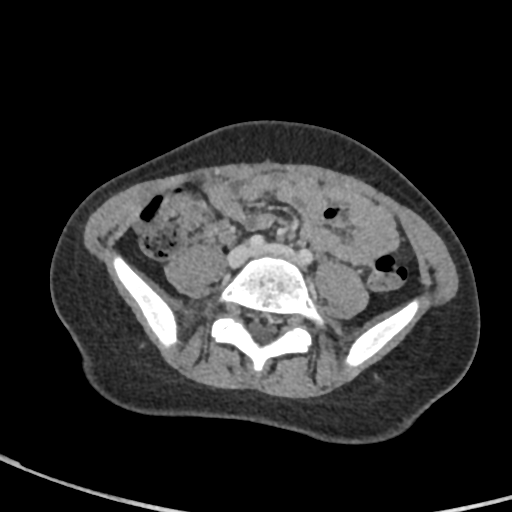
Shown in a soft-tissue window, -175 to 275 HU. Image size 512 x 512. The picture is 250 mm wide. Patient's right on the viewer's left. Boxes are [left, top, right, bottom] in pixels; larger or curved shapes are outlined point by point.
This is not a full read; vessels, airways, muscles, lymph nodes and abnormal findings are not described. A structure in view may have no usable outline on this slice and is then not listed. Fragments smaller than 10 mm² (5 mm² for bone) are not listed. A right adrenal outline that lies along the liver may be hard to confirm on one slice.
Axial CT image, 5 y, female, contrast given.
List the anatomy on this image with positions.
| Label | Position |
|---|---|
| Large bowel | outline 182,184 191,187 197,197 199,226 189,232 185,247 177,254 166,260 153,259 141,250 133,219 148,199; [367, 255, 408, 292] |
| Small bowel | outline 262,171 304,174 320,183 351,189 372,199 391,214 399,244 366,266 352,266 329,252 314,249 302,238 300,214 293,206 280,201 274,192 252,200 237,200 247,212 272,214 274,219 266,228 247,230 240,222 217,210 212,220 202,221 200,201 209,202 204,183 214,178 226,179 |
| Bone | outline 116,258 120,258 167,305 175,322 175,341 173,343 166,346 149,325 140,306 118,277 114,267 114,260; outline 220,318 231,318 241,324 253,342 260,348 271,344 288,331 298,327 309,334 311,342 307,346 306,351 287,352 269,357 264,362 261,369 256,370 252,359 237,346 229,342 216,341 212,335 212,326 214,322; outline 264,257 282,259 297,268 321,322 301,313 264,311 222,299 224,290 246,265; outline 414,301 417,303 417,308 413,316 398,332 376,352 361,363 357,365 350,365 347,362 346,360 350,350 358,338 375,325 397,313 |
| Body surface (skin) | outline 251,120 312,124 334,130 365,145 395,167 433,204 467,254 479,304 479,337 475,354 461,379 413,424 394,437 369,444 337,444 245,421 153,416 124,409 93,387 58,317 50,291 52,258 67,221 82,201 105,182 160,154 217,128 |